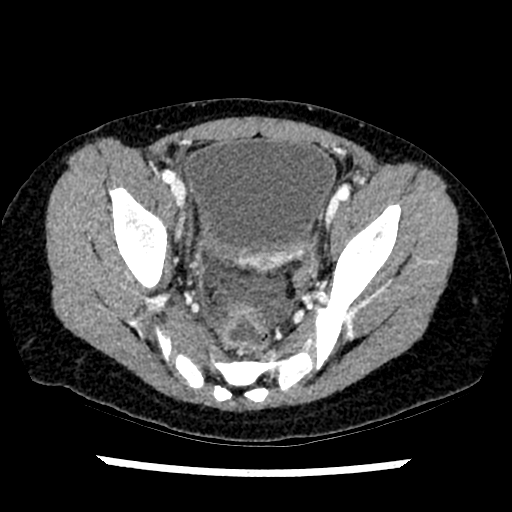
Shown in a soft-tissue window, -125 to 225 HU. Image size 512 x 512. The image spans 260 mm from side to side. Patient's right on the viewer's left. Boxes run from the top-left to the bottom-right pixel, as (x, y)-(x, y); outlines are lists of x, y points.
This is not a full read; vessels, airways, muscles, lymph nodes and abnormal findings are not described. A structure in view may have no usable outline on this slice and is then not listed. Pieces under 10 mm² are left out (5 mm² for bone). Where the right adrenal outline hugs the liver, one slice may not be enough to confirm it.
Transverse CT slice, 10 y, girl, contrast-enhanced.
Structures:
[{"structure": "bladder", "location": ["outline (246, 138) (279, 138) (308, 143) (327, 153) (333, 162) (333, 183) (307, 236) (295, 248) (265, 254) (238, 253) (213, 240) (204, 227) (186, 174) (186, 161) (192, 153) (210, 144)"]},
{"structure": "rectum", "location": ["outline (239, 306) (249, 308) (266, 328) (269, 334) (269, 344) (266, 349) (258, 350) (245, 345) (226, 348) (222, 344) (220, 335) (224, 324) (231, 312)"]},
{"structure": "uterus with cervix", "location": ["outline (298, 248) (302, 248) (305, 251) (305, 254) (301, 258) (272, 270) (247, 269) (241, 267) (238, 263) (238, 257) (240, 255) (269, 255) (295, 250)"]},
{"structure": "large bowel", "location": ["(293, 266)-(308, 287)"]},
{"structure": "bone", "location": ["outline (120, 187) (155, 216) (165, 228) (166, 250) (162, 271) (157, 283) (151, 287) (143, 285) (136, 278) (117, 246) (110, 191)", "(157, 331)-(171, 358)", "outline (179, 355) (182, 355) (187, 358) (201, 374) (203, 383) (200, 387) (192, 387) (180, 373) (176, 366) (176, 358)", "(213, 386)-(231, 401)", "outline (302, 352) (309, 356) (312, 362) (312, 367) (295, 383) (284, 390) (281, 388) (279, 383) (280, 371) (277, 365) (272, 369) (263, 371) (251, 383) (236, 385) (230, 383) (214, 364) (218, 362) (231, 363) (243, 361) (261, 363) (270, 361) (281, 362)", "(245, 388)-(268, 402)", "outline (396, 204) (400, 207) (400, 214) (393, 247) (383, 264) (347, 307) (335, 343) (317, 368) (315, 323) (323, 315) (330, 299) (338, 258) (355, 236) (388, 206)"]},
{"structure": "body surface (skin)", "location": ["outline (215, 98) (290, 100) (342, 112) (419, 147) (468, 189) (491, 221) (510, 258) (511, 270) (510, 300) (489, 358) (473, 384) (444, 399) (349, 431) (266, 445) (246, 445) (172, 431) (65, 389) (45, 385) (32, 376) (19, 351) (1, 300) (1, 215) (16, 192) (49, 154) (88, 130) (138, 112)"]}]